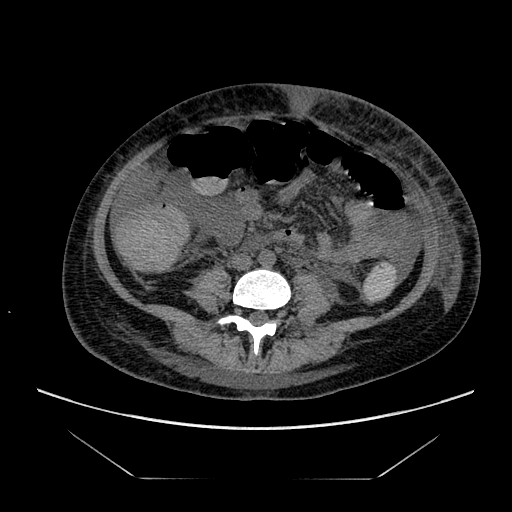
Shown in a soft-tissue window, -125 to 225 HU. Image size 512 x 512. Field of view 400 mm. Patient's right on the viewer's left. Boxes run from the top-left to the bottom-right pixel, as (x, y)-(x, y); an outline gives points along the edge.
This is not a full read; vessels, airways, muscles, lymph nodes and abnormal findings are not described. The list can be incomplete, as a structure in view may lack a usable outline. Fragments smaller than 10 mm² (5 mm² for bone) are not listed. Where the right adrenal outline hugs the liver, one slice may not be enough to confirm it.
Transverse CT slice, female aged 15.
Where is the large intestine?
Outline (160, 201) (172, 205) (185, 214) (190, 230) (189, 239) (165, 271) (158, 274) (143, 273) (130, 268) (122, 260) (115, 243) (115, 227) (120, 218) (131, 208); outline (255, 120) (299, 122) (342, 138) (351, 148) (341, 156) (338, 167) (304, 166) (286, 185) (265, 184) (234, 173) (224, 191) (216, 196) (196, 193) (188, 175) (167, 160) (166, 143) (177, 134) (222, 122) (236, 121) (242, 126); (362, 262)-(396, 302).
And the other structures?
Small intestine: (232, 185)-(262, 220); outline (355, 150) (363, 150) (386, 163) (411, 195) (419, 223) (420, 249) (408, 260) (366, 257) (352, 263) (333, 263) (286, 247) (273, 236) (278, 228) (293, 228) (303, 235) (305, 246) (313, 252) (319, 250) (316, 232) (327, 231) (336, 250) (348, 243) (350, 226) (344, 202) (356, 191) (339, 168) (344, 155); outline (306, 168) (309, 168) (316, 177) (313, 180) (306, 183) (288, 204) (278, 204) (276, 201) (277, 193) (290, 186)
Bones: outline (229, 316) (239, 316) (256, 327) (271, 323) (275, 325) (275, 331) (271, 335) (266, 334) (262, 336) (259, 340) (257, 351) (255, 351) (254, 338) (247, 330) (238, 329) (237, 325) (233, 321) (224, 323) (220, 321) (223, 318); (233, 270)-(289, 309)
Skin surface: outline (254, 83) (326, 88) (378, 106) (418, 134) (455, 180) (477, 229) (481, 255) (479, 286) (463, 327) (431, 357) (387, 377) (313, 399) (214, 399) (132, 377) (92, 354) (74, 334) (62, 293) (64, 252) (76, 209) (97, 171) (126, 139) (167, 109) (204, 92)